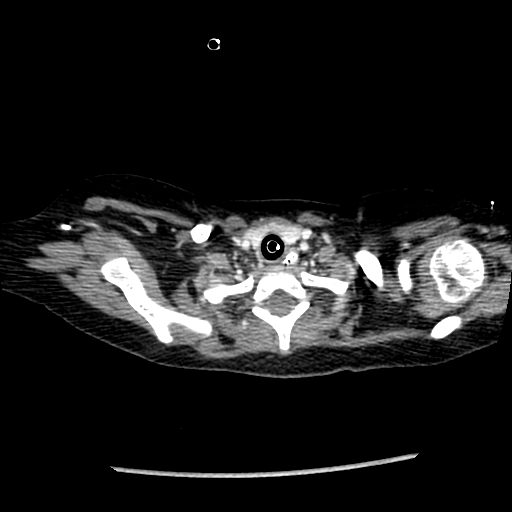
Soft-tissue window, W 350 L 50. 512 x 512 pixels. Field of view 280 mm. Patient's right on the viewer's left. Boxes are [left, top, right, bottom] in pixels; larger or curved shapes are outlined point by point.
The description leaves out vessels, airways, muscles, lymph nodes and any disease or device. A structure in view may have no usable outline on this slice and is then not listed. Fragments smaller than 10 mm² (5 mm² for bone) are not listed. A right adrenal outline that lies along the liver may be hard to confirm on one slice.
Pediatric CT, axial slice, girl aged 8, IV and oral contrast given.
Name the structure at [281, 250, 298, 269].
Esophagus.
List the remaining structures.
- Spinal canal: outline 276,289 285,290 295,300 295,306 292,311 287,315 274,315 270,313 266,308 266,296
- Bones: outline 116,258 125,258 127,260 129,268 138,277 146,296 151,301 166,310 206,321 211,327 209,333 195,330 184,323 172,320 165,326 171,340 168,342 162,341 150,323 130,305 122,289 108,281 101,271 102,266; [191, 224, 210, 242]; outline 250,275 252,277 253,283 252,287 247,291 227,294 217,303 210,302 204,296 204,293 211,288 218,288 225,285 238,284 247,279; outline 303,300 308,302 309,305 307,309 295,320 291,327 289,346 287,349 284,350 279,345 279,338 275,329 269,323 258,317 252,311 252,309 255,306 257,306 267,310 271,315 280,318 290,314 291,311; outline 280,273 291,274 299,282 299,284 305,291 305,297 297,297 278,287 265,298 257,301 254,297 254,294 257,290 259,281 263,277 270,274 277,275; outline 303,271 315,276 329,277 342,282 346,282 347,286 345,291 343,294 337,294 324,286 307,285 302,281 300,275; outline 363,250 376,257 379,262 382,281 382,284 380,286 366,275 356,259 356,256; [398, 260, 411, 290]; outline 458,240 462,240 472,246 480,255 483,264 483,278 481,284 472,289 467,296 453,302 442,298 438,284 430,273 430,262 437,249 445,245 450,246; outline 451,316 459,318 459,325 442,337 434,337 431,334 434,327 443,319
- Skin surface: outline 115,173 154,178 213,198 295,198 342,202 379,190 417,187 448,192 494,208 510,218 511,239 510,301 499,331 487,346 436,365 295,379 167,367 117,349 81,332 47,309 1,288 0,271 2,225 36,213 81,180